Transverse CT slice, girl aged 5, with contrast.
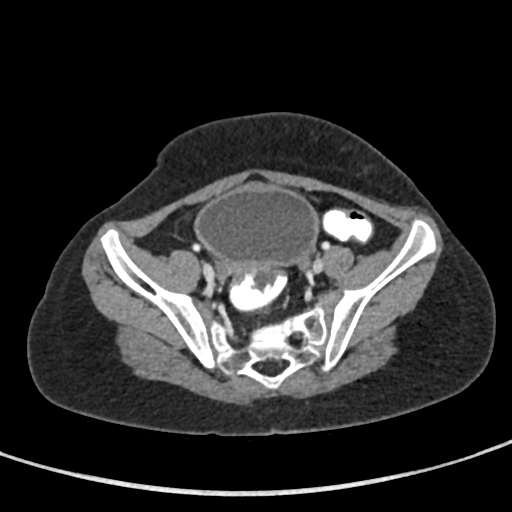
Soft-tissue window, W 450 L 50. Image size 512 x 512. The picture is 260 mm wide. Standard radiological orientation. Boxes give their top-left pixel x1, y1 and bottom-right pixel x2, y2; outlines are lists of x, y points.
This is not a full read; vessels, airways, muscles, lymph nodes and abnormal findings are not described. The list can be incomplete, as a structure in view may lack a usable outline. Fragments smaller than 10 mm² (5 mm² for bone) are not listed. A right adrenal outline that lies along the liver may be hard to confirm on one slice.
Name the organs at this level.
Urinary bladder, gonads (ovaries) and large intestine.
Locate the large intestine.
Outline [255, 266, 282, 268, 287, 272, 287, 281, 280, 293, 269, 303, 251, 311, 240, 312, 230, 301, 230, 283, 237, 268]; outline [332, 207, 355, 209, 367, 215, 373, 223, 373, 235, 371, 239, 366, 243, 361, 244, 358, 243, 352, 236, 348, 240, 342, 241, 326, 233, 322, 228, 322, 217, 325, 211]; 9.4 cm².
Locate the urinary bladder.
Outline [253, 181, 294, 192, 314, 210, 318, 223, 316, 238, 298, 261, 287, 264, 230, 263, 219, 258, 198, 238, 195, 222, 201, 209, 234, 188]; 20.8 cm².
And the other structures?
- Gonads (ovaries): x1=215 y1=261 x2=232 y2=279; x1=297 y1=256 x2=311 y2=270; 1.0 cm²
- Bones: outline [111, 229, 117, 232, 119, 242, 128, 257, 153, 282, 165, 290, 185, 294, 191, 299, 205, 327, 207, 343, 214, 361, 212, 367, 207, 367, 200, 361, 171, 320, 155, 303, 130, 287, 116, 273, 101, 240, 102, 236]; outline [317, 307, 323, 311, 326, 336, 317, 346, 318, 358, 309, 369, 298, 368, 276, 387, 268, 387, 246, 374, 239, 377, 226, 375, 227, 372, 217, 360, 220, 353, 212, 339, 211, 328, 214, 323, 224, 329, 224, 338, 229, 346, 247, 347, 253, 342, 253, 336, 258, 330, 281, 325] with a hole [293, 330, 300, 330, 305, 334, 308, 341, 305, 346, 291, 348, 283, 341] with a hole [267, 358, 277, 360, 286, 358, 290, 365, 274, 378, 264, 377, 250, 367, 253, 363]; outline [416, 220, 427, 224, 433, 232, 435, 249, 394, 276, 372, 295, 364, 306, 344, 350, 336, 362, 325, 370, 323, 368, 326, 364, 326, 347, 330, 338, 334, 310, 344, 296, 344, 291, 364, 288, 377, 278, 398, 255]
- Skin surface: outline [273, 111, 323, 118, 369, 142, 415, 183, 470, 252, 487, 279, 495, 305, 493, 349, 480, 375, 458, 394, 405, 415, 345, 429, 263, 438, 188, 436, 137, 429, 79, 415, 48, 400, 30, 373, 27, 334, 50, 273, 69, 241, 90, 218, 136, 184, 167, 144, 181, 133, 221, 118]